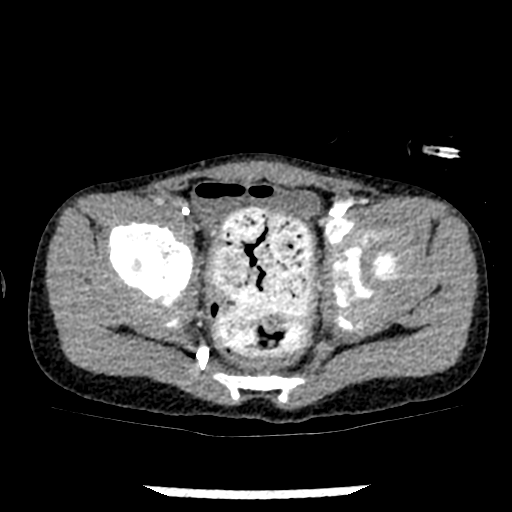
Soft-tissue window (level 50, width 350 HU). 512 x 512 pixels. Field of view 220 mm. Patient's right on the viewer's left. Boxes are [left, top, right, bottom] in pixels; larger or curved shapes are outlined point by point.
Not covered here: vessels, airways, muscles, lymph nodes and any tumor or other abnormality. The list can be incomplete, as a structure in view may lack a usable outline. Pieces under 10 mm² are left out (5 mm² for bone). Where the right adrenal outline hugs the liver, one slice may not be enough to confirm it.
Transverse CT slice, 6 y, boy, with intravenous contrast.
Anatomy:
[{"structure": "urinary bladder", "location": ["outline 203,181 265,183 288,189 309,190 317,194 319,208 312,217 308,218 278,205 247,202 232,207 214,222 205,224 199,220 192,200 194,186"], "area": "6.3 cm²"},
{"structure": "rectum", "location": ["outline 252,204 272,206 296,215 310,228 315,245 316,312 313,333 308,346 297,359 274,369 245,369 230,363 214,345 208,324 205,269 212,240 228,214"], "area": "29.4 cm²"},
{"structure": "left femoral head", "location": ["[372, 252, 400, 280]"], "area": "1.3 cm²"},
{"structure": "other bones", "location": ["outline 132,223 167,228 177,242 189,249 192,265 189,279 169,305 162,302 163,296 153,300 139,288 128,285 112,265 109,245 111,232 117,226 128,226", "[167, 320, 176, 326]", "outline 216,374 225,374 228,376 278,376 282,378 300,378 303,380 303,382 297,384 287,392 287,398 285,401 281,401 279,399 279,396 283,391 281,388 264,390 252,389 248,387 238,387 237,392 239,396 237,399 234,399 228,387 214,377", "[326, 219, 353, 243]", "outline 355,247 359,248 361,251 358,257 359,280 364,288 371,291 371,294 368,297 357,297 355,295 356,292 348,272 343,269 336,271 334,268 334,264 336,262 339,261 341,263 345,262 348,259 348,257 344,253 346,250", "[334, 285, 348, 307]", "[338, 316, 352, 329]"]},
{"structure": "skin surface", "location": ["outline 247,152 303,158 412,184 446,200 463,215 477,235 485,260 489,328 481,361 460,387 437,399 377,413 279,425 220,416 160,415 116,407 77,395 60,386 42,370 28,334 28,293 38,245 54,213 71,196 96,184"]}]